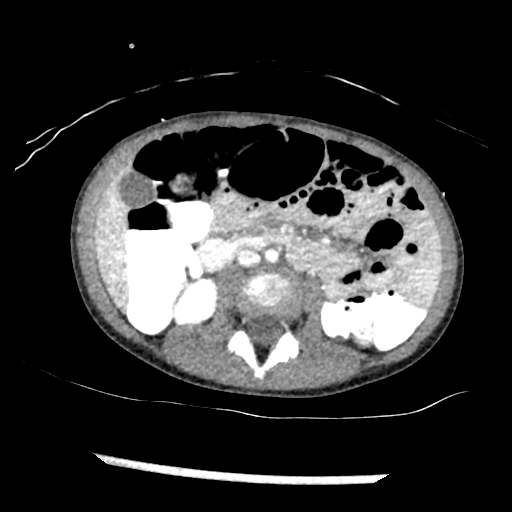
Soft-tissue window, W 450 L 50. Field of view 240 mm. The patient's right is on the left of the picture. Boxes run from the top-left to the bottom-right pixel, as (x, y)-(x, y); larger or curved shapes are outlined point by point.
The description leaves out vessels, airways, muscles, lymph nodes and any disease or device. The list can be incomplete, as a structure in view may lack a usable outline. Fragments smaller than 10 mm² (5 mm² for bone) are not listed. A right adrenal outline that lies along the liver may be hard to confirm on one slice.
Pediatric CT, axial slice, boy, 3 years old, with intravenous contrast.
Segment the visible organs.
[{"structure": "liver", "location": ["outline (121, 168) (123, 171) (117, 178) (114, 191) (119, 202) (125, 207) (128, 306) (124, 313) (116, 305) (106, 288) (94, 245) (94, 225) (98, 202) (112, 177)"]},
{"structure": "gallbladder", "location": ["(116, 171)-(155, 206)"]},
{"structure": "large intestine", "location": ["outline (262, 122) (275, 123) (281, 128) (300, 128) (318, 135) (324, 141) (324, 157) (319, 171) (308, 184) (271, 202) (243, 195) (224, 179) (209, 201) (212, 210) (209, 228) (194, 246) (203, 275) (178, 294) (162, 331) (156, 334) (140, 331) (127, 318) (130, 293) (126, 211) (151, 203) (157, 191) (151, 178) (131, 168) (136, 153) (153, 138) (170, 132) (215, 123) (241, 126)", "outline (388, 288) (395, 289) (405, 303) (419, 306) (426, 311) (424, 319) (405, 342) (388, 351) (377, 352) (373, 348) (377, 339) (377, 329) (370, 323) (361, 324) (350, 340) (334, 340) (325, 335) (321, 326) (324, 300) (336, 302) (354, 293) (380, 292)", "outline (343, 142) (349, 142) (381, 158) (386, 162) (385, 165) (382, 169) (373, 173) (365, 173) (355, 169) (350, 166) (340, 155) (340, 146)"]},
{"structure": "right kidney", "location": ["(171, 278)-(216, 325)"]},
{"structure": "duodenum", "location": ["outline (256, 229) (276, 229) (283, 234) (292, 234) (295, 238) (294, 241) (287, 246) (272, 243) (261, 250) (244, 247) (237, 253) (230, 264) (210, 274) (204, 271) (196, 253) (196, 247) (203, 238) (207, 236) (228, 237) (233, 234)"]},
{"structure": "small intestine", "location": ["outline (328, 137) (340, 141) (338, 155) (349, 167) (362, 174) (374, 175) (394, 164) (409, 176) (424, 198) (442, 242) (439, 284) (428, 308) (406, 301) (394, 285) (379, 290) (357, 289) (334, 300) (325, 297) (315, 274) (296, 271) (286, 259) (285, 249) (297, 239) (296, 230) (290, 223) (276, 227) (251, 227) (226, 235) (209, 230) (214, 218) (211, 200) (224, 182) (246, 198) (277, 202) (308, 186) (318, 176) (326, 158)"]},
{"structure": "spinal canal", "location": ["(246, 313)-(282, 347)"]},
{"structure": "left kidney", "location": ["(355, 326)-(375, 347)"]},
{"structure": "skeleton", "location": ["outline (238, 331) (244, 332) (248, 337) (253, 349) (256, 363) (259, 367) (261, 367) (266, 362) (279, 339) (287, 332) (289, 332) (298, 342) (298, 352) (294, 358) (289, 358) (286, 362) (278, 362) (267, 369) (261, 378) (257, 377) (254, 375) (254, 370) (247, 362) (241, 356) (237, 355) (234, 351) (230, 351) (228, 348) (230, 339)", "(243, 274)-(288, 305)"]},
{"structure": "outer skin contour", "location": ["outline (215, 112) (297, 119) (359, 134) (401, 154) (432, 180) (444, 196) (459, 232) (463, 276) (451, 319) (425, 354) (394, 374) (346, 391) (306, 398) (267, 397) (217, 391) (173, 377) (136, 357) (102, 330) (84, 303) (71, 256) (72, 215) (84, 181) (100, 158) (122, 139) (166, 120)"]}]